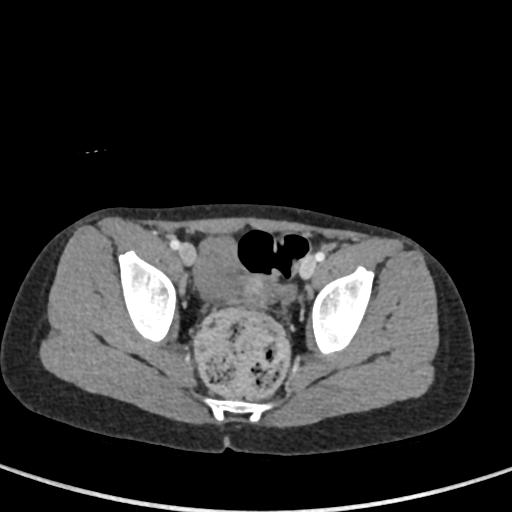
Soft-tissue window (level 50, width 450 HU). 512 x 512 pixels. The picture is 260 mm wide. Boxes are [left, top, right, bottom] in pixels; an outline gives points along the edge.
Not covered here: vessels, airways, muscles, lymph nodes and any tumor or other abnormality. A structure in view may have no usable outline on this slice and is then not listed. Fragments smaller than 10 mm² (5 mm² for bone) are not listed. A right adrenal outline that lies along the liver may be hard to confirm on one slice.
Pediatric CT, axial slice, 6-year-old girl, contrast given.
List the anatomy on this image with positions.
The urinary bladder is at outline 218,235 230,236 236,241 235,255 242,272 241,285 236,293 228,297 203,299 196,289 193,265 198,255 199,242 204,238. Rectum: outline 226,306 261,310 275,318 287,333 291,347 287,373 276,390 264,400 224,397 208,388 200,377 194,354 194,334 210,313. The uterus and cervix are at outline 244,275 266,277 273,280 277,284 278,299 270,309 262,309 247,304 228,304 219,306 215,303 216,301 227,299 237,294 242,289 242,281. The large intestine is at outline 249,229 261,229 277,235 289,231 296,232 306,236 311,241 311,250 300,262 295,273 288,281 244,273 237,255 237,245 240,235. The gonad (ovary) is at [279, 283, 297, 305]. Bones: outline 129,251 133,251 140,259 163,273 171,282 175,292 175,306 171,323 166,334 158,341 144,337 136,329 126,306 119,256; outline 207,399 219,401 238,401 250,404 269,405 270,407 264,409 260,413 259,418 255,421 252,421 250,419 250,417 253,414 252,411 230,411 227,409 224,409 222,411 223,418 219,420 216,418 211,406 206,401; outline 359,266 373,273 370,295 362,318 347,345 340,350 323,353 318,347 313,330 314,302 325,286 353,273. The skin surface is at outline 220,203 272,204 340,216 402,234 430,253 453,281 467,312 473,338 472,384 467,400 455,418 424,435 334,453 304,456 199,453 99,435 48,419 24,406 1,383 1,327 34,260 59,232 80,218 106,208 165,208.